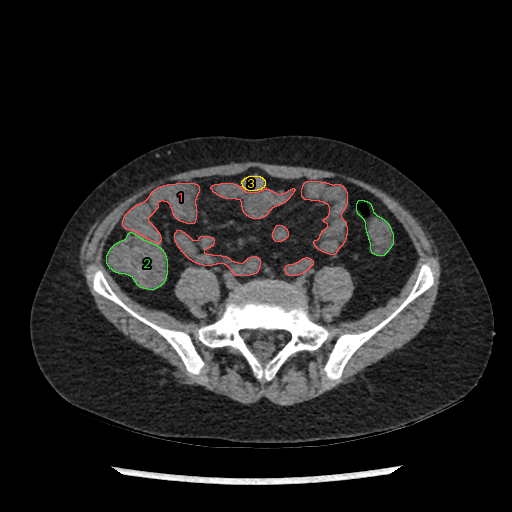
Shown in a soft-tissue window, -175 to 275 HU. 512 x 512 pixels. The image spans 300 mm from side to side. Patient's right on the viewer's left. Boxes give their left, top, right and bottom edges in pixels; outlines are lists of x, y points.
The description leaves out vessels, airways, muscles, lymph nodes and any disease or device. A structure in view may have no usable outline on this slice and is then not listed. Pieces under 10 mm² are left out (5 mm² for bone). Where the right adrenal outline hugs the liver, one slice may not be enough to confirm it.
Transverse CT slice, male, 10 years old.
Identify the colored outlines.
1: small intestine
2: large intestine
3: urinary bladder
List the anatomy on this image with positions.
The small intestine is at outline (176, 183) (194, 183) (199, 186) (199, 192) (195, 200) (196, 219) (194, 223) (186, 223) (178, 220) (173, 215) (170, 205) (166, 201) (161, 200) (157, 203) (158, 207) (148, 218) (160, 234) (161, 240) (159, 243) (133, 230) (126, 229) (122, 225) (124, 215) (135, 205) (143, 202) (154, 189) (163, 185); outline (176, 230) (181, 230) (193, 240) (197, 240) (200, 236) (212, 237) (214, 239) (213, 245) (204, 250) (204, 252) (207, 254) (226, 256) (232, 261) (239, 263) (242, 263) (249, 257) (256, 256) (260, 259) (259, 269) (256, 273) (249, 275) (235, 275) (223, 263) (212, 265) (196, 263) (189, 259) (177, 246) (174, 240) (174, 233); outline (220, 183) (236, 184) (246, 192) (257, 192) (266, 188) (278, 194) (282, 194) (292, 188) (295, 190) (285, 202) (273, 207) (265, 216) (260, 218) (252, 218) (243, 212) (239, 199) (225, 198) (212, 191) (210, 187) (214, 184); left=272, top=225, right=288, bottom=241; left=284, top=257, right=313, bottom=275; outline (306, 181) (320, 181) (333, 185) (340, 184) (347, 192) (347, 204) (341, 214) (346, 222) (347, 234) (345, 241) (335, 254) (323, 252) (313, 243) (313, 241) (319, 237) (321, 231) (327, 226) (322, 220) (328, 215) (329, 207) (322, 201) (304, 199) (301, 196) (301, 188); 27.3 cm². Large intestine: left=106, top=232, right=167, bottom=289; outline (358, 200) (364, 200) (369, 202) (372, 206) (373, 211) (378, 216) (384, 219) (391, 228) (393, 233) (393, 244) (384, 255) (376, 255) (370, 250) (370, 243) (365, 228) (365, 222) (356, 211) (356, 203); 12.2 cm². Urinary bladder: left=241, top=176, right=265, bottom=190; 1.1 cm². Bones: outline (98, 272) (103, 275) (110, 290) (117, 298) (134, 313) (160, 328) (186, 334) (189, 337) (195, 352) (202, 361) (202, 366) (199, 371) (196, 373) (189, 371) (181, 356) (174, 347) (157, 330) (134, 317) (120, 304) (99, 293) (94, 288) (94, 277); outline (248, 304) (277, 306) (287, 312) (300, 310) (312, 323) (321, 327) (327, 336) (315, 349) (300, 349) (290, 354) (270, 378) (260, 376) (236, 347) (207, 345) (199, 336) (199, 331) (219, 321) (229, 306) (242, 308) with a hole (246, 327) (279, 328) (291, 333) (290, 341) (279, 353) (271, 369) (263, 372) (257, 367) (257, 361) (238, 333) (240, 329); outline (423, 266) (427, 266) (431, 272) (433, 277) (431, 285) (407, 303) (397, 317) (384, 324) (367, 339) (350, 356) (343, 367) (341, 374) (337, 378) (334, 379) (328, 376) (325, 367) (337, 341) (346, 334) (360, 334) (366, 332) (379, 325) (394, 313) (412, 292). Skin surface at outline (288, 135) (328, 138) (373, 154) (409, 178) (450, 221) (479, 272) (493, 316) (491, 350) (483, 371) (469, 392) (439, 413) (393, 431) (303, 443) (158, 438) (126, 429) (66, 401) (38, 365) (32, 347) (30, 318) (38, 286) (54, 249) (82, 202) (106, 178) (130, 161) (172, 142) (204, 136) (268, 138).